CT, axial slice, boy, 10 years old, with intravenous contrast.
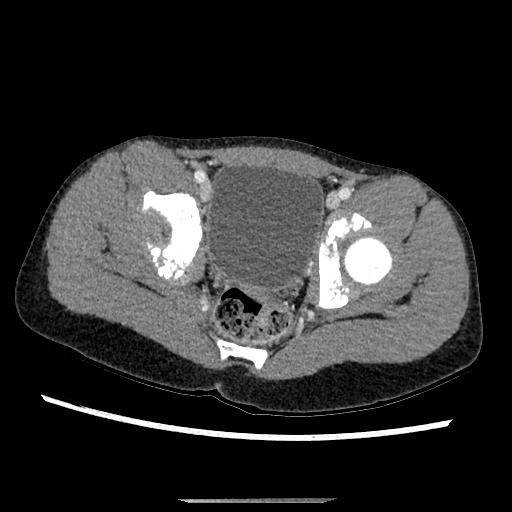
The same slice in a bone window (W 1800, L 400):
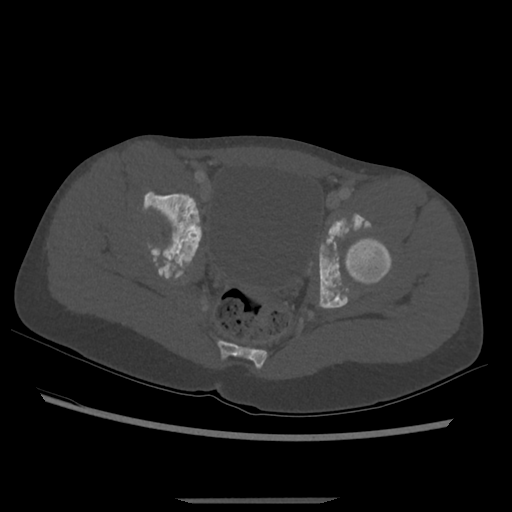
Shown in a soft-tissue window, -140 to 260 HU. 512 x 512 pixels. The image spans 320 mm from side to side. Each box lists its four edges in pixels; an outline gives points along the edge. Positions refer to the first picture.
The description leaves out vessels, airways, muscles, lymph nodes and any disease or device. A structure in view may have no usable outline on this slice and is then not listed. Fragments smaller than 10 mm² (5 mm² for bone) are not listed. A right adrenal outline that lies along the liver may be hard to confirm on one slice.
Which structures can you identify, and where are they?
Urinary bladder: outline (236, 162) (295, 170) (314, 178) (323, 190) (323, 216) (315, 251) (308, 268) (293, 285) (273, 290) (239, 285) (221, 276) (208, 259) (206, 220) (214, 178) (219, 168). The rectum is at outline (228, 284) (268, 292) (285, 300) (293, 318) (289, 332) (279, 341) (268, 345) (241, 343) (220, 335) (214, 327) (212, 313) (220, 292). Left femoral head at left=345, top=238, right=391, bottom=284. Other bones: outline (149, 191) (159, 195) (187, 194) (195, 201) (199, 212) (201, 238) (195, 254) (178, 277) (172, 275) (166, 278) (160, 275) (158, 267) (163, 264) (164, 257) (160, 255) (154, 261) (150, 251) (151, 248) (162, 250) (169, 244) (172, 227) (157, 210) (152, 207) (144, 208) (144, 195); outline (220, 340) (230, 342) (245, 348) (255, 348) (264, 350) (267, 355) (263, 364) (260, 367) (257, 367) (250, 359) (242, 356) (229, 355) (226, 357) (222, 357) (218, 345) (218, 342); outline (355, 214) (367, 220) (370, 224) (369, 227) (362, 226) (356, 230) (350, 229) (343, 236) (335, 239) (341, 277) (340, 290) (346, 295) (347, 302) (340, 307) (322, 307) (319, 304) (320, 246) (325, 241) (328, 230) (334, 221) (345, 219) (349, 223). Skin surface: outline (140, 136) (285, 138) (363, 162) (395, 168) (418, 178) (455, 209) (471, 240) (482, 320) (482, 340) (476, 357) (462, 370) (388, 401) (337, 411) (281, 413) (240, 405) (210, 391) (187, 391) (151, 383) (102, 365) (38, 335) (20, 317) (15, 289) (20, 268) (46, 209) (62, 184) (83, 162) (112, 146).